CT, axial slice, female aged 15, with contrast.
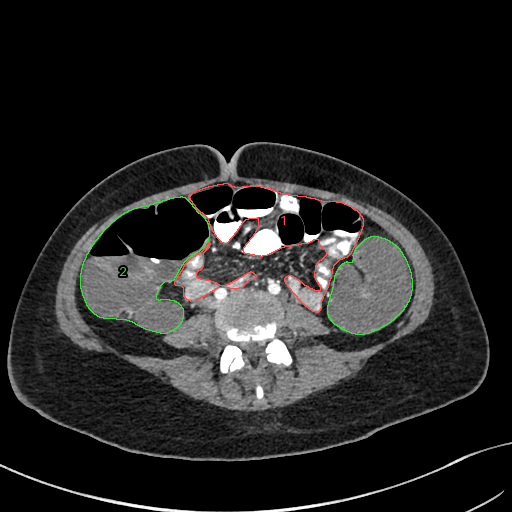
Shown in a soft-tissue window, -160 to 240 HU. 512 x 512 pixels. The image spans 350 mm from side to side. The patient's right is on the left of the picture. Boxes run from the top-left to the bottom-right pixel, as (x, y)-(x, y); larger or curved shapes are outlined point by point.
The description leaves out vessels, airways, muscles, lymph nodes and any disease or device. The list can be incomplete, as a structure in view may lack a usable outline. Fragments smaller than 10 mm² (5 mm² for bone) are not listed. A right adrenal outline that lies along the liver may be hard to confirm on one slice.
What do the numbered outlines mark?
1: small intestine
2: large intestine
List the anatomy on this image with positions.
Large intestine: outline (180, 196) (192, 204) (209, 227) (205, 245) (183, 263) (173, 280) (160, 286) (156, 295) (159, 300) (174, 300) (181, 305) (181, 323) (167, 333) (160, 333) (125, 319) (103, 318) (94, 314) (86, 305) (80, 288) (82, 264) (94, 241) (124, 212); outline (370, 236) (385, 238) (400, 249) (411, 272) (412, 290) (406, 306) (393, 320) (369, 333) (355, 334) (330, 320) (327, 305) (338, 267) (346, 261) (351, 262) (355, 248)
Small intestine: outline (208, 242) (210, 243) (209, 247) (203, 253) (203, 266) (196, 273) (198, 278) (210, 280) (220, 285) (225, 285) (250, 271) (253, 272) (256, 277) (250, 279) (242, 287) (218, 287) (199, 299) (190, 301) (183, 296) (183, 288) (180, 285) (175, 285) (174, 281) (184, 264) (191, 257) (200, 252); outline (223, 183) (235, 187) (256, 185) (289, 195) (342, 202) (360, 213) (363, 226) (359, 237) (351, 253) (333, 266) (318, 312) (305, 306) (284, 281) (291, 275) (310, 288) (320, 289) (314, 271) (316, 263) (326, 252) (318, 240) (285, 246) (262, 256) (244, 253) (243, 247) (258, 226) (257, 218) (249, 218) (227, 243) (221, 242) (208, 219) (188, 195)
Bones: outline (227, 346) (236, 346) (240, 350) (243, 364) (238, 369) (228, 370) (224, 372) (220, 367) (220, 360); outline (269, 324) (273, 324) (275, 326) (275, 332) (272, 338) (282, 342) (287, 349) (291, 359) (290, 363) (287, 365) (283, 363) (275, 363) (268, 359) (266, 348) (273, 339) (272, 338) (253, 339) (250, 337) (247, 340) (237, 341) (231, 339) (228, 336) (228, 331) (231, 329) (235, 329) (239, 334) (251, 335) (255, 332) (254, 329) (257, 326) (265, 327); (256, 387)-(263, 397)
Skin surface: outline (256, 142) (287, 144) (347, 162) (404, 194) (434, 221) (461, 263) (485, 326) (489, 359) (487, 371) (478, 387) (443, 407) (351, 443) (310, 453) (249, 461) (194, 461) (133, 453) (60, 425) (25, 405) (15, 394) (8, 375) (12, 321) (36, 259) (70, 209) (109, 175) (150, 154) (201, 144) (228, 155)